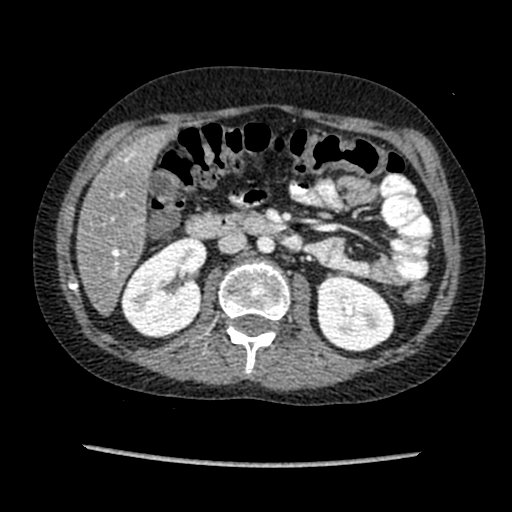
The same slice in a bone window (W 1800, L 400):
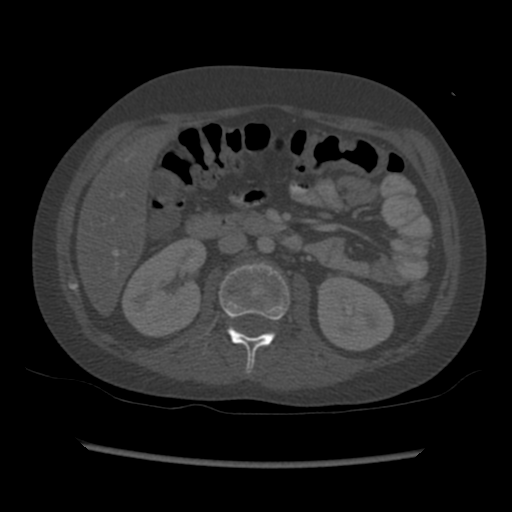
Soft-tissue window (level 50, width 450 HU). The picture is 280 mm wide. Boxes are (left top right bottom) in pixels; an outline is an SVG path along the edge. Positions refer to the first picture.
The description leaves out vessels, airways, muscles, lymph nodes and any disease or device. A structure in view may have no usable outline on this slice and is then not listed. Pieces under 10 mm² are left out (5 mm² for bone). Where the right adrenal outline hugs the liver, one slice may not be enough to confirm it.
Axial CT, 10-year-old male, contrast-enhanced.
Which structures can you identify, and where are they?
[{"structure": "liver", "location": ["outline M169 129L173 132L157 152L147 176L141 251L125 278L115 307L103 315L84 289L77 262V235L84 200L95 177L114 155L135 140Z"]},
{"structure": "right kidney", "location": ["outline M180 239L198 240L206 251L203 263L192 276L200 293L197 312L187 325L175 332L163 336L146 335L138 331L124 313V290L141 265Z"]},
{"structure": "gallbladder", "location": ["(149 172 176 200)"]},
{"structure": "large intestine", "location": ["outline M249 120L264 122L284 136H289L297 126L336 132L343 139L358 134L380 148L399 152L408 170L367 177L346 170L322 168L316 173L305 172L295 176L294 158L288 152L270 149L255 154L244 152L241 155V172L223 174L210 189L198 186L191 189L180 213V224L161 238L151 240L150 196L159 202L171 203L178 194L176 176L154 169L171 138L182 128L199 123L218 121L229 127Z", "(403 280 430 305)"]},
{"structure": "duodenum", "location": ["(185 212 237 239)", "outline M251 217L264 218L291 228L299 236L301 241V248L298 251H295L267 233L259 235L249 233L246 230L245 222L248 218Z"]},
{"structure": "small intestine", "location": ["(231 184 271 207)", "outline M323 171L354 175L371 181L376 191V199L368 204L348 206L344 212H339L298 203L288 196L293 182H309Z", "outline M394 173L404 176L414 185L421 207L431 221L426 257L428 270L425 275L405 285L383 284L324 267L304 250L308 244L336 236L343 239L344 253L354 260L368 262L388 254L395 231L383 218L384 199L380 183L385 176Z"]},
{"structure": "spinal canal", "location": ["(235 315 266 334)"]},
{"structure": "left kidney", "location": ["outline M331 277L355 280L372 289L386 302L394 320L393 329L388 337L362 351L338 347L325 337L318 323V293L320 284Z"]},
{"structure": "bones", "location": ["outline M259 263L267 264L277 270L285 281L289 293L287 309L279 319L275 320L258 313H245L230 317L220 303L218 293L221 288L220 282L237 267Z", "outline M230 327L249 337H255L268 332H277L281 339L277 345L270 344L267 346H260L255 351L254 362L251 371L247 373L245 370L247 362V350L243 344H236L232 342L227 332V330Z"]},
{"structure": "skin surface", "location": ["outline M208 66L319 70L365 78L411 101L441 134L463 169L479 206L485 240V273L479 311L469 335L451 360L432 377L392 397L357 404L307 407L256 399H180L141 393L109 383L78 364L55 338L37 300L32 255L38 208L54 170L73 144L128 93L160 76Z"]}]